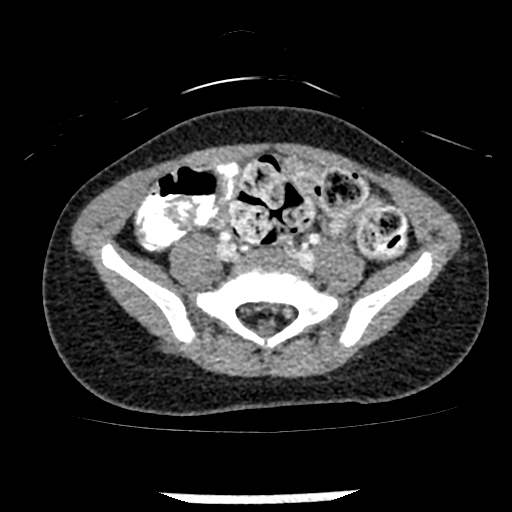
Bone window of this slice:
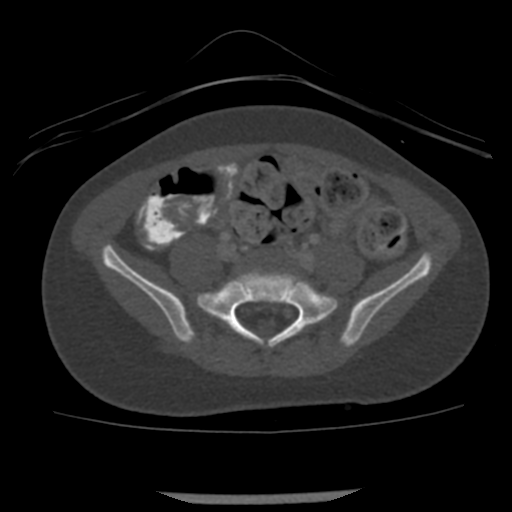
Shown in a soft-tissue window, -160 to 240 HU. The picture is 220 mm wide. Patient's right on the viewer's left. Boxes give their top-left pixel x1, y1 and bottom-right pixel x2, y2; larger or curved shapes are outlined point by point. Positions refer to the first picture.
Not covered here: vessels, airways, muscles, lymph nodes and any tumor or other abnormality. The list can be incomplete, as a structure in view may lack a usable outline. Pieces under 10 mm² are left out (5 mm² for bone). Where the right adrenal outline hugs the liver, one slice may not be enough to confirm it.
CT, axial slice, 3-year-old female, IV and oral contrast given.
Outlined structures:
| Label | Position |
|---|---|
| Large intestine | outline [192, 163, 209, 166, 217, 174, 220, 212, 216, 222, 208, 228, 198, 227, 194, 221, 194, 203, 186, 198, 175, 198, 167, 207, 167, 216, 188, 235, 162, 252, 146, 249, 134, 238, 132, 232, 136, 208, 160, 175]; outline [264, 152, 288, 154, 321, 166, 345, 168, 360, 174, 371, 192, 406, 216, 409, 235, 404, 254, 384, 262, 367, 260, 356, 245, 352, 224, 346, 219, 328, 217, 321, 209, 312, 224, 285, 245, 253, 246, 234, 238, 227, 221, 230, 201, 246, 164] |
| Small intestine | outline [177, 199, 184, 199, 193, 204, 194, 210, 192, 218, 193, 224, 197, 229, 189, 231, 169, 216, 168, 211, 170, 204]; outline [234, 161, 239, 162, 241, 164, 241, 170, 226, 207, 225, 222, 227, 226, 219, 232, 214, 232, 211, 230, 219, 220, 222, 210, 221, 181, 216, 165]; x1=324 y1=219 x2=351 y2=239 |
| Bones | outline [107, 244, 109, 244, 133, 270, 179, 298, 185, 309, 185, 317, 194, 332, 189, 342, 182, 341, 175, 335, 161, 308, 143, 290, 115, 270, 104, 265, 101, 251]; outline [255, 272, 287, 273, 295, 276, 319, 294, 336, 300, 337, 306, 323, 319, 305, 326, 296, 334, 270, 347, 267, 344, 268, 339, 297, 318, 299, 312, 294, 305, 260, 300, 246, 301, 236, 307, 236, 317, 244, 327, 263, 339, 263, 344, 260, 344, 234, 331, 224, 321, 197, 304, 200, 296, 217, 294, 231, 282]; outline [425, 252, 429, 253, 431, 257, 431, 268, 428, 274, 410, 284, 386, 302, 373, 315, 358, 340, 352, 345, 346, 346, 341, 342, 340, 338, 346, 327, 353, 306, 360, 299, 384, 288, 401, 277] |
| Skin surface | outline [241, 106, 294, 106, 342, 118, 433, 178, 466, 209, 478, 230, 487, 259, 487, 307, 473, 345, 440, 380, 406, 397, 379, 403, 299, 405, 171, 417, 135, 412, 108, 403, 83, 386, 66, 367, 51, 339, 42, 295, 48, 245, 66, 204, 93, 176, 164, 130, 204, 113] |